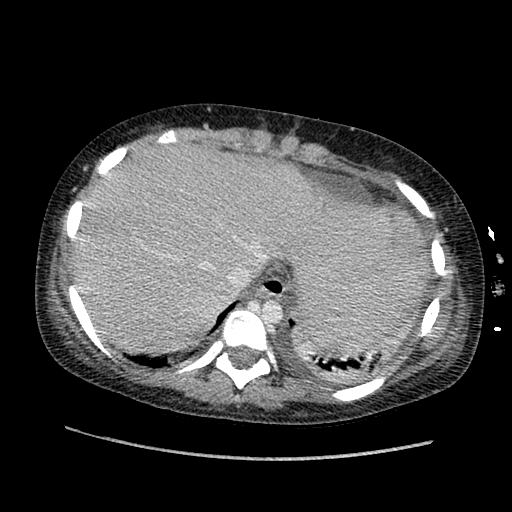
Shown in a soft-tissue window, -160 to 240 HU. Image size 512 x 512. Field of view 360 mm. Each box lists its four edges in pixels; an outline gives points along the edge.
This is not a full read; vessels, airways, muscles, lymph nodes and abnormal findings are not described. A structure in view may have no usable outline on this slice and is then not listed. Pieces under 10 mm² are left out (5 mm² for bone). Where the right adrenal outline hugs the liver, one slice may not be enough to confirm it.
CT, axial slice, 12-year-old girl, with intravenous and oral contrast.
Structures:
[{"structure": "liver", "location": ["outline (168, 143) (192, 144) (285, 162) (337, 202) (386, 210) (392, 240) (385, 258) (372, 276) (351, 284) (301, 284) (294, 279) (293, 265) (289, 260) (271, 258) (193, 343) (159, 353) (127, 351) (110, 344) (95, 331) (79, 287) (77, 243) (82, 218) (94, 192) (116, 166) (141, 150)"]},
{"structure": "right lung", "location": ["left=147, top=359, right=163, bottom=366"]},
{"structure": "spinal canal", "location": ["outline (237, 346) (248, 346) (253, 350) (255, 360) (252, 366) (249, 368) (236, 369) (230, 361) (230, 353)"]},
{"structure": "esophagus", "location": ["outline (268, 277) (278, 278) (285, 284) (286, 289) (283, 296) (268, 297) (261, 294) (258, 288) (259, 282) (262, 279)"]},
{"structure": "spleen", "location": ["outline (398, 210) (416, 223) (425, 251) (423, 284) (415, 306) (390, 336) (370, 349) (355, 354) (326, 349) (308, 335) (302, 324) (298, 311) (300, 292) (314, 283) (352, 287) (372, 279) (394, 244) (392, 217)"]},
{"structure": "skeleton", "location": ["outline (76, 202) (80, 202) (83, 205) (81, 206) (82, 214) (80, 222) (74, 234) (75, 237) (72, 238) (67, 233) (66, 223) (70, 208)", "outline (71, 286) (75, 288) (80, 297) (96, 336) (109, 354) (107, 354) (98, 347) (82, 327) (72, 307) (69, 297) (69, 288)", "outline (120, 148) (125, 149) (124, 156) (105, 174) (101, 174) (98, 170) (101, 162) (109, 154)", "left=158, top=131, right=175, bottom=143", "outline (218, 341) (222, 343) (222, 347) (208, 363) (201, 367) (181, 372) (179, 371) (198, 360) (209, 350) (213, 344)", "outline (223, 353) (227, 354) (227, 358) (231, 365) (237, 370) (247, 370) (257, 363) (260, 359) (264, 359) (269, 366) (269, 371) (267, 373) (261, 374) (251, 379) (246, 382) (241, 388) (239, 388) (229, 375) (216, 365) (217, 359)", "outline (237, 310) (247, 311) (262, 323) (265, 332) (265, 345) (267, 347) (266, 349) (252, 348) (245, 344) (233, 346) (226, 343) (223, 335) (225, 324) (230, 314)", "outline (380, 378) (382, 378) (383, 381) (379, 387) (372, 392) (359, 398) (352, 400) (341, 400) (333, 395) (340, 390) (355, 387)", "outline (397, 182) (415, 191) (425, 202) (432, 215) (430, 217) (423, 214) (401, 191)", "outline (436, 298) (439, 304) (438, 314) (428, 334) (422, 335) (421, 324) (423, 316) (428, 306)", "outline (435, 240) (437, 240) (444, 254) (444, 270) (446, 271) (444, 275) (439, 274) (435, 270) (431, 257) (431, 247) (432, 243)"]},
{"structure": "outer skin contour", "location": ["outline (184, 104) (243, 106) (366, 130) (412, 151) (449, 183) (464, 205) (477, 234) (488, 282) (477, 346) (469, 365) (455, 383) (443, 391) (372, 417) (327, 425) (299, 425) (296, 429) (288, 425) (212, 419) (159, 409) (93, 385) (56, 361) (40, 334) (34, 303) (38, 242) (54, 188) (75, 156) (107, 129) (145, 112)"]}]